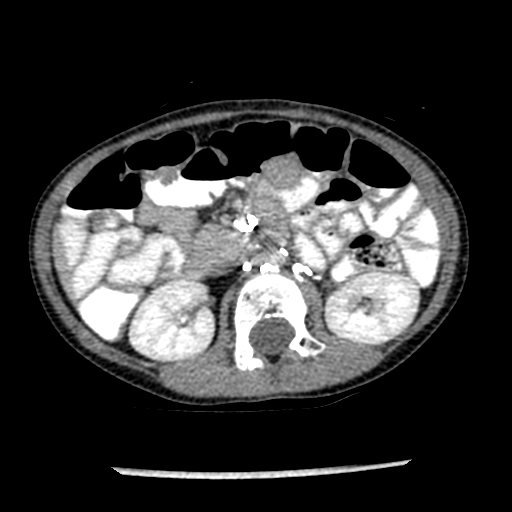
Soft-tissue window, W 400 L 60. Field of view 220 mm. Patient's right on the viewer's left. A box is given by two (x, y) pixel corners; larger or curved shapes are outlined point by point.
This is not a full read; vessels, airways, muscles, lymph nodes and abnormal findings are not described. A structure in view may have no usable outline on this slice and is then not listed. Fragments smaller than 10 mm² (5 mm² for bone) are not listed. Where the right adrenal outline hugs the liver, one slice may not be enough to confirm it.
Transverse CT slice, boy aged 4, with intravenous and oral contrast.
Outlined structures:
Liver at outline (56, 226) (59, 232) (71, 280) (76, 304) (75, 305) (64, 288) (56, 265) (53, 250). The small bowel is at outline (146, 197) (155, 208) (189, 211) (198, 215) (193, 233) (195, 249) (189, 251) (181, 262) (181, 276) (148, 285) (103, 279) (79, 300) (58, 218) (63, 216) (84, 221) (94, 212) (107, 211) (119, 214) (130, 226); outline (291, 155) (308, 174) (347, 176) (372, 204) (383, 204) (399, 197) (414, 182) (431, 207) (439, 230) (439, 254) (432, 281) (420, 287) (408, 272) (396, 240) (391, 236) (384, 237) (367, 226) (357, 229) (347, 238) (323, 272) (299, 258) (288, 240) (265, 231) (247, 204) (245, 193) (258, 183) (265, 164). Large bowel: outline (236, 112) (293, 113) (343, 122) (393, 153) (411, 175) (400, 193) (374, 201) (347, 172) (307, 169) (291, 152) (268, 159) (251, 184) (230, 186) (206, 205) (192, 208) (164, 206) (155, 203) (146, 193) (130, 222) (116, 209) (93, 209) (88, 217) (62, 213) (62, 205) (72, 186) (113, 150) (166, 128); (79, 284)-(144, 340); outline (366, 230) (371, 231) (382, 240) (392, 239) (394, 241) (401, 258) (403, 269) (399, 271) (385, 267) (372, 267) (353, 273) (341, 282) (335, 281) (331, 277) (333, 265) (344, 253) (348, 242) (359, 232). Right kidney: outline (175, 280) (196, 282) (205, 288) (205, 301) (193, 311) (199, 314) (206, 309) (213, 317) (213, 330) (208, 346) (201, 352) (178, 360) (161, 361) (141, 353) (133, 345) (129, 335) (130, 326) (144, 301) (158, 287). Duodenum: (183, 250)-(247, 278). Pancreas at (197, 225)-(246, 251). The vertebral canal is at (250, 318)-(294, 353). Left kidney: outline (374, 271) (401, 274) (415, 283) (418, 299) (413, 318) (396, 335) (381, 343) (367, 343) (333, 333) (325, 318) (328, 298) (352, 279). Bone: outline (266, 271) (268, 273) (274, 271) (294, 282) (306, 306) (303, 320) (305, 329) (324, 347) (314, 355) (310, 353) (302, 356) (289, 347) (295, 337) (294, 327) (282, 316) (262, 316) (248, 334) (248, 341) (253, 350) (252, 356) (259, 359) (262, 365) (252, 370) (247, 368) (242, 370) (237, 366) (235, 357) (234, 318) (237, 301) (245, 284). Body surface (skin) at outline (225, 99) (291, 100) (357, 114) (388, 128) (415, 146) (441, 169) (453, 186) (463, 208) (468, 233) (468, 264) (462, 289) (436, 330) (388, 373) (354, 389) (322, 398) (187, 405) (152, 395) (96, 366) (76, 351) (48, 318) (32, 280) (28, 240) (34, 210) (51, 181) (80, 156) (151, 119) (179, 108).